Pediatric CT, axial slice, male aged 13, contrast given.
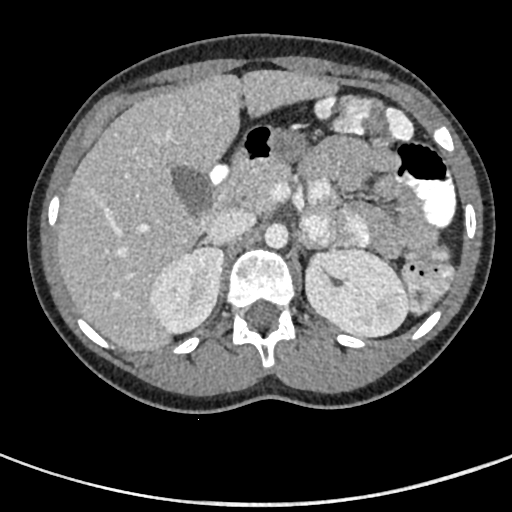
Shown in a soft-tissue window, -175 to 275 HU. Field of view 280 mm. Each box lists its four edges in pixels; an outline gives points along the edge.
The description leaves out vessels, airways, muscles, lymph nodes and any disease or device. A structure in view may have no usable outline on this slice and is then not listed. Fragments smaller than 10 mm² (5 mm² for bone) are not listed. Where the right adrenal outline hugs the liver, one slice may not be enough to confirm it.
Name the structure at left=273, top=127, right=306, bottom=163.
Stomach.
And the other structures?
- Liver: outline (254, 70) (293, 72) (333, 82) (339, 85) (339, 89) (332, 94) (277, 107) (254, 118) (242, 105) (236, 134) (207, 172) (177, 161) (167, 167) (165, 176) (169, 188) (200, 236) (194, 245) (171, 258) (156, 273) (147, 291) (149, 311) (173, 336) (173, 341) (145, 352) (122, 349) (86, 320) (62, 279) (57, 253) (58, 228) (70, 178) (105, 129) (134, 104) (212, 76) (231, 74) (241, 77)
- Right kidney: outline (204, 246) (214, 246) (223, 252) (223, 266) (214, 306) (209, 315) (195, 328) (182, 333) (172, 333) (154, 315) (149, 302) (150, 289) (157, 276) (170, 262) (182, 254)
- Gallbladder: left=167, top=164, right=215, bottom=218
- Duodenum: outline (262, 123) (270, 124) (273, 127) (272, 155) (275, 160) (265, 160) (251, 167) (239, 180) (234, 189) (235, 203) (241, 211) (226, 210) (220, 212) (208, 231) (203, 232) (199, 228) (198, 222) (212, 210) (216, 201) (217, 187) (230, 177) (230, 161) (238, 142) (249, 127)
- Large intestine: left=209, top=162, right=229, bottom=185; outline (342, 94) (370, 96) (377, 98) (388, 107) (400, 110) (412, 123) (413, 135) (392, 146) (379, 146) (370, 143) (361, 135) (329, 128) (316, 116) (314, 106) (321, 98); outline (440, 245) (445, 245) (451, 255) (455, 277) (446, 294) (434, 306) (421, 314) (415, 314) (410, 310) (410, 296) (401, 275) (402, 262) (409, 252) (426, 250)
- Pancreas: left=235, top=162, right=291, bottom=217
- Spinal canal: left=246, top=300, right=278, bottom=328
- Small intestine: outline (332, 134) (354, 136) (386, 149) (406, 141) (422, 140) (441, 152) (453, 180) (456, 211) (452, 221) (439, 233) (434, 246) (405, 251) (393, 264) (381, 252) (368, 247) (348, 245) (310, 249) (305, 245) (298, 234) (298, 222) (306, 208) (306, 197) (296, 165) (305, 158) (312, 142)
- Left kidney: outline (340, 249) (368, 251) (382, 259) (398, 277) (407, 296) (408, 309) (403, 320) (391, 332) (378, 337) (351, 334) (323, 317) (308, 302) (305, 278) (310, 260) (321, 252)
- Bones: left=48, top=197, right=59, bottom=224; left=78, top=319, right=107, bottom=347; left=174, top=337, right=198, bottom=353; outline (252, 250) (272, 252) (282, 259) (288, 270) (293, 292) (287, 305) (294, 337) (280, 339) (275, 343) (273, 364) (268, 367) (263, 365) (262, 357) (252, 343) (233, 342) (236, 315) (246, 323) (250, 331) (262, 339) (275, 331) (280, 323) (282, 311) (277, 303) (268, 299) (260, 297) (243, 307) (237, 307) (228, 300) (233, 267) (241, 256); left=337, top=334, right=364, bottom=347; left=412, top=312, right=440, bottom=339; left=434, top=127, right=453, bottom=150; left=465, top=204, right=475, bottom=237
- Skin surface: outline (246, 32) (337, 40) (369, 48) (394, 60) (420, 78) (457, 119) (473, 143) (489, 179) (495, 210) (495, 241) (487, 281) (475, 308) (449, 344) (423, 371) (392, 393) (368, 403) (340, 409) (318, 409) (264, 400) (214, 413) (179, 413) (148, 405) (109, 385) (72, 352) (52, 326) (34, 289) (26, 247) (30, 197) (48, 155) (78, 109) (109, 78) (143, 58) (195, 40)